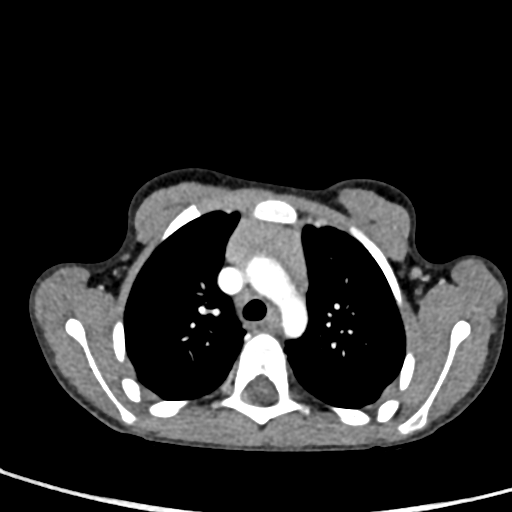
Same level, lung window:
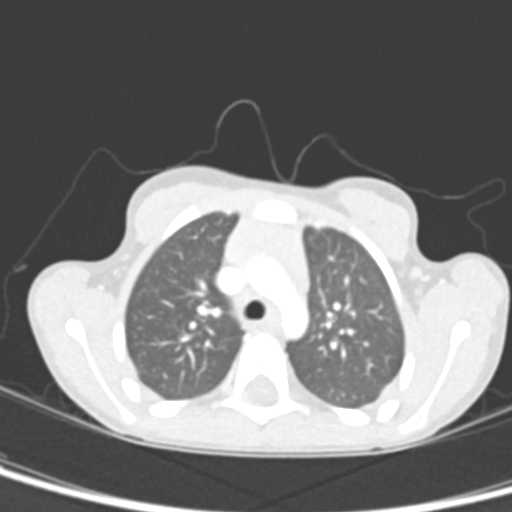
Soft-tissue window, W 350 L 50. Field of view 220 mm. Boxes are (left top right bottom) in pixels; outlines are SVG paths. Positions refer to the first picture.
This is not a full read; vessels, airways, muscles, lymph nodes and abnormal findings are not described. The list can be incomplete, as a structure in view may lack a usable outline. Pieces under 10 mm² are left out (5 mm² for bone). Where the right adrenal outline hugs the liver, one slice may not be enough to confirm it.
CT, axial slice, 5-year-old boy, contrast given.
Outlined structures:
The vertebral canal is at outline M256 379L268 380L274 386L276 390V398L273 402L265 405H258L249 401L246 394L247 387L251 381Z. Right lung at outline M213 212L237 216L223 246L221 264L213 282L229 301V313L243 331L241 344L225 376L210 391L194 397L167 399L140 380L128 354L126 307L134 284L152 255L175 232Z with a hole M199 279L206 283L207 288L201 298L192 293L199 288Z with a hole M205 299L211 307L217 306L222 310L218 318L197 313L195 308Z. The left lung is at outline M307 226L335 228L356 240L368 252L389 286L403 326L404 355L398 373L374 401L360 407L333 405L308 391L297 379L285 351L286 343L299 338L308 326L309 278L302 242V233Z. Thymus at outline M245 219L283 226L298 234L305 269L304 279L299 278L292 272L283 257L260 245H253L237 263H233L227 258L226 250L228 243L241 222Z. Esophagus at (251 314 280 333). Bone: outline M70 319L77 320L81 324L84 330L87 348L103 381L115 399L135 418L131 422H127L122 418L118 407L102 387L89 364L83 346L66 331L65 325L67 321Z; (113 322 124 361); (122 379 139 401); (150 401 185 417); outline M193 205L199 212V215L190 219L164 237V233L169 225L183 211Z; outline M260 334H266L278 343L284 359L287 396L293 402L306 406L309 409L308 414L294 409L271 417L263 423H258L235 408L223 405L222 402L234 393L240 357L246 344Z with a hole M259 373H264L278 390L280 400L275 406H252L239 398L244 386Z; outline M268 200L280 201L289 205L295 213L294 221L282 222L261 219L257 217L254 214L256 207L260 203Z; (334 408 368 425); outline M352 228L361 233L382 253L397 283L400 294L399 301L396 298L383 270L365 245L352 232Z; (378 400 397 421); outline M459 321L466 322L470 327V332L457 345L455 349L448 370L427 410L425 423L420 427L411 429L406 433H403L399 429V427L421 408L438 382L448 358L451 332L454 326Z; (400 354 414 389). Body surface (skin) at outline M182 168H206L299 187L370 179L401 192L413 209L417 242L427 256L436 260L462 256L483 258L494 265L510 285L507 313L510 321L495 367L476 398L456 417L416 443L396 449L343 455L290 456L174 449L116 431L89 413L61 386L41 351L30 318L33 287L40 276L54 266L95 261L112 253L122 240L130 205L137 192L153 178Z.